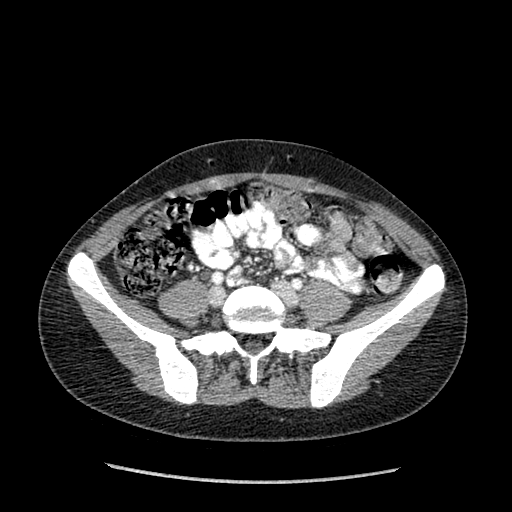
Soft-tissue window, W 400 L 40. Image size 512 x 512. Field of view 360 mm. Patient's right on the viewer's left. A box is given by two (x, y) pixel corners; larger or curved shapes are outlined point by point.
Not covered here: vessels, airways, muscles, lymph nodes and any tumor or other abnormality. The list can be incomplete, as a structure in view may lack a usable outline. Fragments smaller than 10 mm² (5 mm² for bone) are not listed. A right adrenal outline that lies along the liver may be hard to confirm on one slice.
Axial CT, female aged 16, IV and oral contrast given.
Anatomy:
- Small intestine: outline (232, 188) (244, 191) (268, 211) (280, 225) (283, 236) (302, 255) (310, 250) (298, 241) (298, 227) (312, 224) (324, 230) (328, 227) (324, 209) (329, 205) (341, 207) (351, 228) (347, 249) (363, 265) (365, 291) (353, 293) (303, 272) (283, 275) (271, 251) (249, 248) (243, 236) (234, 240) (240, 254) (236, 262) (244, 276) (253, 281) (229, 286) (224, 271) (209, 268) (198, 257) (189, 219) (198, 198) (212, 190)
- Large intestine: outline (181, 194) (192, 198) (186, 219) (190, 251) (185, 265) (155, 296) (147, 299) (136, 297) (124, 288) (119, 279) (114, 249) (128, 229) (146, 212) (163, 200); outline (250, 182) (263, 182) (305, 194) (312, 198) (319, 210) (310, 219) (298, 226) (287, 228) (269, 209) (248, 192) (247, 187); outline (354, 211) (366, 214) (385, 230) (393, 240) (402, 267) (402, 278) (399, 287) (391, 294) (385, 295) (373, 289) (368, 272) (368, 263) (358, 257) (350, 247) (354, 229) (348, 216)
- Bones: outline (80, 252) (92, 261) (105, 290) (128, 316) (174, 339) (177, 349) (192, 364) (196, 372) (197, 386) (194, 401) (184, 403) (167, 393) (160, 374) (155, 346) (138, 337) (113, 312) (72, 280) (68, 273) (68, 266) (72, 258); outline (217, 332) (226, 332) (231, 335) (245, 353) (242, 354) (237, 350) (232, 349) (220, 354) (214, 351) (207, 355) (201, 353) (196, 349) (187, 349) (182, 344) (184, 340) (190, 339) (195, 336); outline (245, 286) (260, 286) (272, 291) (280, 299) (283, 305) (283, 311) (279, 316) (282, 327) (323, 332) (329, 335) (329, 342) (308, 351) (295, 349) (286, 352) (276, 347) (273, 348) (257, 359) (257, 375) (256, 381) (253, 383) (250, 380) (251, 358) (271, 343) (275, 332) (237, 331) (229, 325) (223, 311) (226, 300) (232, 292) with a hole (252, 306) (267, 307) (277, 317) (267, 321) (241, 320) (234, 317) (239, 309); outline (433, 265) (438, 266) (443, 273) (443, 287) (383, 331) (360, 352) (345, 375) (339, 393) (330, 402) (319, 407) (313, 405) (310, 398) (312, 368) (329, 353) (338, 336) (365, 326) (391, 310) (424, 271)
- Skin surface: outline (240, 138) (305, 144) (343, 158) (408, 206) (450, 252) (463, 279) (467, 299) (465, 343) (446, 384) (414, 414) (379, 429) (306, 442) (184, 439) (140, 429) (98, 413) (75, 399) (54, 376) (40, 344) (38, 305) (50, 267) (68, 240) (108, 201) (168, 158) (203, 144)